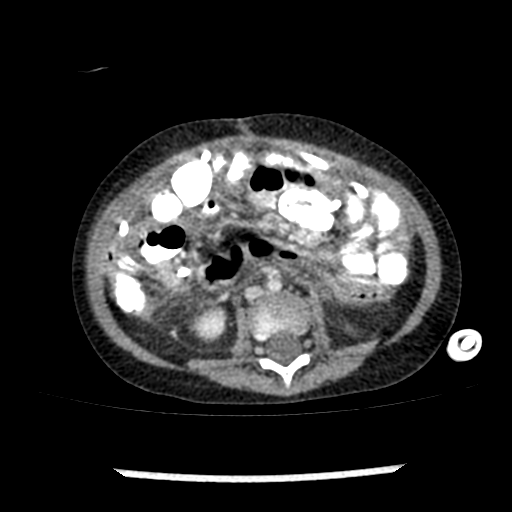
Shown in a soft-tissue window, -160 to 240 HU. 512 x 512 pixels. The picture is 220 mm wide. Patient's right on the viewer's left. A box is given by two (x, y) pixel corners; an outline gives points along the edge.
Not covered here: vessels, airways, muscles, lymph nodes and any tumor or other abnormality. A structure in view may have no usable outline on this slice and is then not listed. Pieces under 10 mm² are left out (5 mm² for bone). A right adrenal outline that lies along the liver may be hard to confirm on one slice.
CT, axial slice, girl, younger than 2 years, IV and oral contrast given.
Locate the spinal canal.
Outline (279, 330) (288, 330) (292, 332) (297, 337) (301, 346) (300, 353) (290, 363) (286, 365) (280, 364) (271, 359) (265, 349) (266, 341) (269, 336) (271, 334) (275, 334).
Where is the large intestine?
Outline (142, 195) (149, 197) (149, 203) (145, 238) (139, 252) (149, 264) (149, 268) (141, 276) (141, 281) (152, 295) (168, 302) (150, 321) (130, 317) (117, 308) (108, 295) (104, 280) (104, 257) (112, 232) (129, 207); outline (257, 234) (291, 242) (348, 272) (386, 283) (390, 289) (390, 301) (374, 303) (369, 307) (343, 303) (334, 297) (323, 279) (273, 256) (249, 259) (238, 278) (225, 289) (210, 292) (198, 284) (196, 270) (206, 256) (226, 250) (235, 240) (247, 241); 18.1 cm².
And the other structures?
- Small intestine: outline (242, 141) (270, 142) (310, 152) (364, 174) (389, 191) (403, 206) (413, 229) (413, 256) (406, 282) (400, 286) (390, 285) (379, 277) (346, 269) (338, 250) (340, 230) (337, 227) (327, 231) (308, 229) (270, 211) (244, 218) (222, 216) (214, 223) (200, 250) (202, 257) (194, 271) (197, 285) (194, 301) (181, 304) (152, 293) (143, 279) (151, 264) (140, 250) (147, 236) (151, 201) (147, 189) (171, 165) (208, 148); 45.1 cm²
- Right kidney: outline (217, 305) (221, 307) (224, 312) (224, 328) (222, 333) (216, 339) (211, 342) (207, 342) (192, 330) (191, 325) (198, 315); 1.6 cm²
- Bones: outline (303, 354) (307, 354) (309, 356) (309, 361) (294, 371) (288, 384) (286, 384) (283, 377) (278, 372) (270, 368) (263, 368) (259, 361) (263, 358) (267, 358) (281, 366) (286, 367)
- Skin surface: outline (274, 115) (306, 116) (338, 124) (393, 155) (418, 178) (445, 216) (457, 251) (459, 294) (449, 327) (445, 331) (435, 329) (427, 358) (395, 381) (290, 403) (197, 401) (152, 391) (125, 379) (92, 344) (78, 314) (72, 289) (72, 251) (94, 193) (129, 154) (165, 130) (192, 122)